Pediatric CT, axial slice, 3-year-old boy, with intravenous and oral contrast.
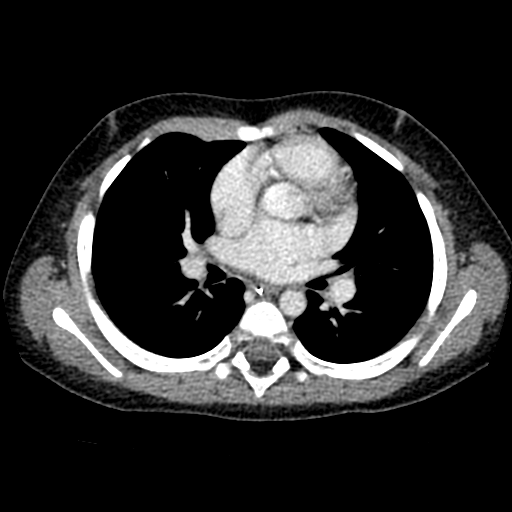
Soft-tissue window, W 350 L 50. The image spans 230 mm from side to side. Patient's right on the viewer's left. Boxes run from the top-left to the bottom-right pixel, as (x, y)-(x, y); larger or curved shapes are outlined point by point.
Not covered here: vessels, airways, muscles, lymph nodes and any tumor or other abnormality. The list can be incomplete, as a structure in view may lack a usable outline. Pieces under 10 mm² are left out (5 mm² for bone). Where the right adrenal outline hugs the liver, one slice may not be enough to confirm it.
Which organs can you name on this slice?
Right lung, heart, spinal canal, esophagus and left lung.
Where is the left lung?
Outline (338, 138) (361, 145) (403, 179) (425, 223) (431, 256) (429, 289) (412, 323) (383, 350) (351, 361) (313, 353) (296, 330) (297, 320) (306, 312) (314, 295) (319, 300) (317, 311) (326, 316) (337, 338) (340, 320) (364, 313) (352, 306) (364, 277) (359, 267) (400, 269) (386, 265) (383, 259) (376, 259) (368, 253) (387, 225) (377, 227) (373, 222) (368, 231) (359, 230) (362, 219) (361, 184) (354, 166) (335, 144).
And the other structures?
- Right lung: outline (174, 133) (192, 136) (205, 143) (234, 141) (241, 144) (211, 181) (208, 193) (211, 231) (203, 237) (196, 237) (190, 213) (188, 210) (184, 212) (180, 232) (184, 251) (175, 262) (179, 273) (191, 283) (179, 304) (184, 304) (195, 292) (210, 298) (213, 286) (237, 280) (243, 288) (243, 308) (235, 324) (216, 344) (188, 356) (159, 353) (131, 338) (106, 309) (93, 268) (96, 225) (108, 190) (143, 149) (162, 136)
- Heart: outline (301, 133) (322, 138) (349, 167) (356, 198) (356, 220) (350, 235) (326, 264) (301, 281) (279, 285) (239, 268) (220, 248) (215, 239) (218, 232) (211, 191) (219, 171) (244, 148)
- Spinal canal: (246, 339)-(275, 369)
- Esophagus: (252, 283)-(280, 299)
- Bones: outline (57, 307) (61, 308) (68, 315) (77, 328) (98, 352) (121, 373) (120, 376) (115, 376) (112, 374) (79, 338) (56, 323) (52, 314) (54, 309); (77, 214)-(93, 281); outline (87, 295) (89, 295) (122, 335) (150, 353) (173, 359) (192, 358) (212, 350) (226, 337) (230, 344) (229, 351) (227, 355) (207, 369) (183, 372) (158, 372) (146, 369) (125, 357) (109, 342) (92, 314); outline (127, 155) (129, 156) (129, 159) (110, 184) (100, 194) (100, 189) (107, 173) (116, 163); (138, 139)-(148, 149); (216, 364)-(228, 378); outline (238, 352) (241, 352) (243, 354) (249, 365) (249, 369) (259, 377) (266, 375) (282, 357) (284, 357) (287, 360) (289, 367) (266, 387) (261, 395) (258, 396) (256, 395) (255, 389) (246, 379) (242, 371) (232, 363) (232, 360); (238, 127)-(272, 140); (240, 302)-(286, 337); outline (414, 338) (416, 338) (414, 345) (396, 364) (378, 375) (362, 379) (339, 378) (330, 376) (326, 373) (315, 373) (308, 369) (296, 357) (293, 351) (296, 343) (299, 342) (308, 353) (320, 360) (335, 364) (352, 364) (377, 358); (296, 373)-(307, 382); outline (356, 134) (368, 138) (390, 153) (401, 164) (402, 168) (398, 169) (381, 157) (360, 141) (356, 137); outline (419, 193) (427, 199) (432, 207) (437, 226) (444, 243) (447, 267) (446, 281) (441, 299) (431, 314) (429, 309) (429, 299) (433, 281) (434, 254) (430, 228) (418, 200); outline (471, 289) (476, 293) (475, 303) (471, 310) (452, 328) (431, 358) (424, 365) (420, 365) (421, 359) (427, 353) (441, 332) (450, 322) (464, 296)
- Skin surface: outline (306, 91) (360, 94) (411, 115) (447, 146) (510, 230) (510, 303) (491, 353) (481, 368) (432, 397) (396, 409) (291, 421) (240, 421) (113, 409) (71, 393) (35, 371) (23, 358) (14, 338) (1, 300) (1, 282) (42, 194) (82, 138) (113, 110) (157, 94) (191, 92) (261, 98)